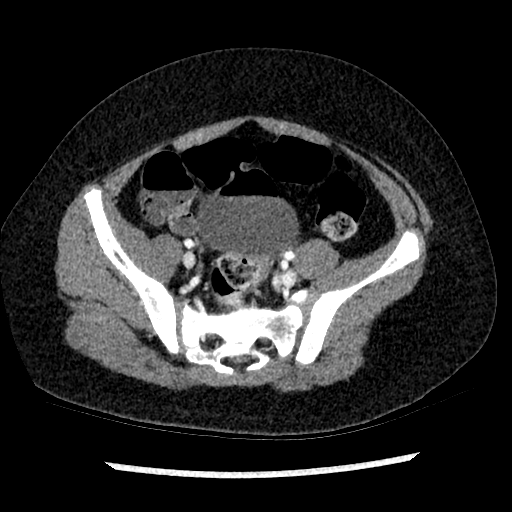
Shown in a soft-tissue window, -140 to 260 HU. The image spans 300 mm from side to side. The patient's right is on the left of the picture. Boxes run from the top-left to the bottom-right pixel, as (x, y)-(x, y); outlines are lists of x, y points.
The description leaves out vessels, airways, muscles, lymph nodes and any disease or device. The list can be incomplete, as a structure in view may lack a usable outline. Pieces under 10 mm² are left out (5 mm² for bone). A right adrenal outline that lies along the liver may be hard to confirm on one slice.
Transverse CT slice, 6 y, girl, with intravenous contrast.
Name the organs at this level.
Small intestine, large intestine, urinary bladder and rectum.
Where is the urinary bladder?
Outline (210, 196) (279, 198) (289, 204) (297, 216) (297, 235) (286, 248) (264, 257) (252, 257) (210, 247) (201, 241) (197, 227) (200, 204) (204, 198).
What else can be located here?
Small intestine: (336, 154)-(353, 171)
Large intestine: outline (278, 134) (326, 146) (332, 152) (336, 166) (365, 191) (367, 205) (357, 231) (350, 238) (332, 241) (316, 228) (316, 184) (279, 182) (279, 192) (274, 195) (216, 194) (191, 173) (203, 197) (197, 208) (193, 235) (176, 235) (166, 223) (153, 225) (143, 218) (137, 199) (141, 169) (146, 158) (154, 152) (173, 150) (181, 158) (184, 149) (221, 136) (238, 136) (258, 143) (274, 141)
Rectum: (210, 253)-(267, 308)
Bones: outline (92, 189) (101, 192) (101, 202) (107, 222) (122, 250) (138, 269) (159, 282) (171, 296) (176, 313) (177, 352) (171, 352) (155, 332) (133, 284) (101, 248) (84, 197); outline (198, 302) (209, 316) (227, 315) (240, 308) (252, 307) (278, 312) (289, 305) (295, 305) (301, 311) (302, 322) (295, 331) (294, 344) (288, 354) (280, 355) (269, 337) (259, 336) (250, 346) (248, 353) (221, 357) (219, 362) (233, 371) (230, 374) (221, 373) (210, 364) (190, 361) (186, 356) (187, 347) (182, 341) (181, 333) (182, 311) (187, 305) (199, 312) with a hole (204, 331) (219, 335) (224, 342) (212, 351) (203, 349) (198, 344) (197, 337); (247, 351)-(268, 370); (291, 290)-(307, 302); outline (407, 231) (413, 233) (418, 239) (418, 257) (399, 269) (363, 285) (342, 302) (328, 326) (321, 348) (314, 359) (305, 364) (298, 361) (296, 355) (314, 303) (323, 293) (355, 285) (378, 270) (392, 254)
Skin surface: outline (251, 46) (306, 50) (354, 64) (394, 88) (433, 126) (461, 170) (491, 251) (497, 299) (487, 338) (463, 366) (415, 403) (374, 421) (326, 433) (256, 436) (165, 427) (107, 415) (57, 399) (44, 391) (28, 371) (1, 298) (1, 223) (66, 134) (111, 93) (170, 62) (213, 50)